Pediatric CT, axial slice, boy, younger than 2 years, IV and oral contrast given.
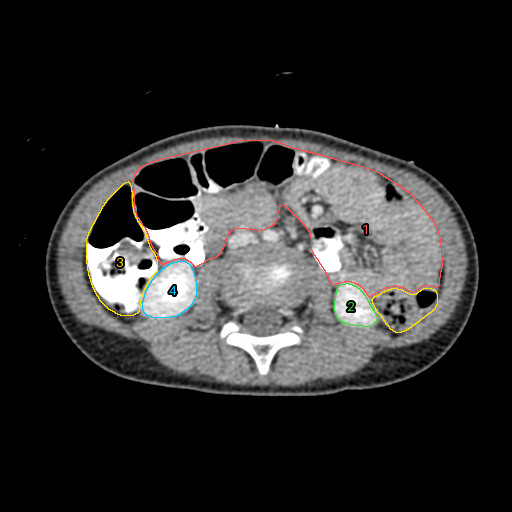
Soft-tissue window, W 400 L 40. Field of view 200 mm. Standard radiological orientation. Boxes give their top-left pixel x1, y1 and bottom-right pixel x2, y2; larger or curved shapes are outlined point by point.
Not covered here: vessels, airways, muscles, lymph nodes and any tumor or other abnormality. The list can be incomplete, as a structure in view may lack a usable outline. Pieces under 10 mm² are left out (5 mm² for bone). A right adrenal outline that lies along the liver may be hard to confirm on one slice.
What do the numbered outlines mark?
1: small bowel
2: left kidney
3: large bowel
4: right kidney
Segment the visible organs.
Large bowel: outline [128, 181, 133, 211, 156, 256, 157, 271, 143, 291, 139, 311, 133, 315, 120, 315, 108, 309, 92, 287, 86, 263, 86, 238, 106, 200]; outline [391, 288, 401, 289, 410, 294, 415, 294, 423, 288, 431, 288, 437, 293, 437, 304, 431, 312, 411, 327, 401, 332, 395, 332, 385, 323, 371, 300, 374, 296]
Small bowel: outline [241, 140, 280, 142, 375, 170, 400, 185, 415, 198, 437, 227, 442, 257, 439, 285, 423, 285, 413, 292, 394, 285, 371, 296, 350, 281, 333, 285, 311, 250, 308, 230, 284, 205, 279, 207, 274, 224, 265, 229, 232, 229, 221, 252, 197, 266, 184, 258, 160, 263, 135, 212, 134, 174, 143, 165, 161, 158]
Right kidney: outline [177, 261, 189, 263, 193, 270, 196, 281, 195, 299, 187, 309, 175, 316, 151, 317, 146, 315, 142, 309, 142, 301, 149, 283, 162, 268]
Left kidney: outline [345, 283, 352, 284, 363, 292, 378, 317, 373, 324, 369, 326, 353, 325, 344, 323, 337, 318, 334, 311, 336, 289, 339, 285]
Bone: outline [228, 323, 235, 324, 238, 327, 237, 332, 242, 334, 248, 334, 255, 337, 267, 337, 291, 332, 295, 334, 299, 340, 291, 345, 280, 347, 273, 354, 267, 371, 262, 374, 259, 371, 255, 359, 250, 353, 239, 346, 228, 343, 228, 337, 226, 335, 223, 337, 221, 335, 224, 326]; x1=270 y1=267 x2=289 y2=280
Body surface (skin): outline [219, 127, 294, 128, 330, 134, 407, 160, 427, 171, 450, 192, 473, 234, 478, 282, 473, 307, 462, 331, 436, 362, 410, 378, 380, 387, 315, 396, 241, 396, 164, 387, 120, 377, 97, 365, 74, 344, 56, 316, 46, 281, 48, 243, 65, 205, 87, 180, 114, 162, 173, 136]